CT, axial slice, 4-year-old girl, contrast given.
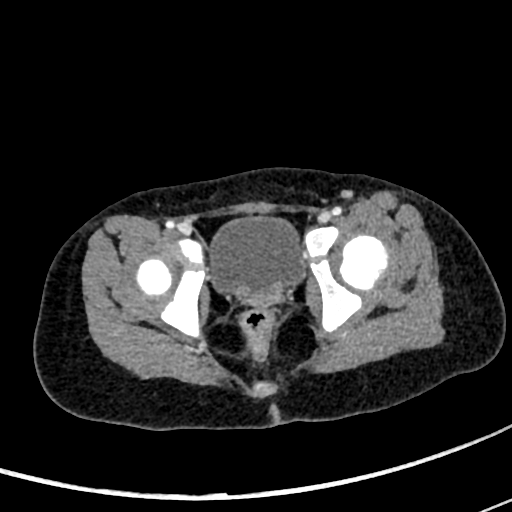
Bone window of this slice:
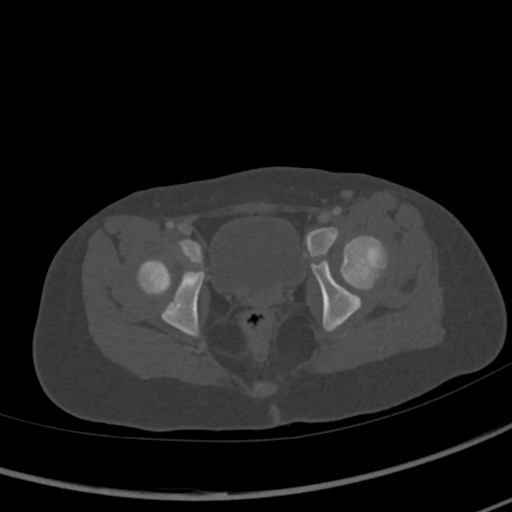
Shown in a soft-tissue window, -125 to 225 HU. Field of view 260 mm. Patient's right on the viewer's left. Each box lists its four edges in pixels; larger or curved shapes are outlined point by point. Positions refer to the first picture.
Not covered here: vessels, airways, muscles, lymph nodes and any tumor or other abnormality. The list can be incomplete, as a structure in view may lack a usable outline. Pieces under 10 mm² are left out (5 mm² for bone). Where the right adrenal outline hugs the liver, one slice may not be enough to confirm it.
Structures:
Right femoral head: outline (148, 259) (160, 260) (165, 264) (170, 273) (169, 287) (166, 292) (162, 295) (148, 295) (142, 290) (138, 283) (138, 269) (140, 265) (145, 260); 2.7 cm²
Urinary bladder: outline (245, 217) (281, 218) (292, 224) (299, 237) (298, 249) (305, 265) (305, 276) (299, 284) (289, 285) (275, 294) (247, 296) (218, 291) (213, 286) (210, 244) (222, 225); 16.8 cm²
Rectum: outline (248, 310) (266, 310) (270, 312) (275, 318) (275, 324) (269, 342) (268, 353) (267, 356) (261, 361) (257, 361) (252, 356) (242, 327) (242, 319); 3.3 cm²
Left femoral head: outline (358, 235) (371, 235) (380, 240) (389, 257) (386, 269) (375, 286) (371, 289) (364, 290) (353, 287) (348, 284) (339, 273) (344, 245); 5.5 cm²
Other bones: outline (200, 270) (203, 271) (204, 277) (197, 297) (198, 334) (193, 336) (166, 322) (161, 317) (161, 314) (166, 306) (173, 300) (184, 273) (186, 271) (197, 272); left=179, top=239, right=201, bottom=263; outline (330, 227) (333, 227) (337, 230) (338, 233) (336, 238) (323, 255) (311, 256) (306, 244) (307, 234) (319, 228); outline (323, 260) (327, 261) (333, 279) (349, 292) (358, 296) (361, 301) (359, 308) (331, 331) (326, 330) (322, 324) (322, 294) (318, 281) (310, 265) (312, 263) (318, 264)
Skin surface: outline (268, 167) (309, 168) (373, 176) (413, 190) (447, 210) (477, 245) (501, 294) (507, 313) (507, 331) (496, 356) (476, 371) (451, 379) (389, 409) (336, 421) (294, 423) (268, 429) (147, 431) (89, 421) (58, 406) (38, 378) (33, 342) (46, 276) (66, 240) (95, 214) (136, 192)